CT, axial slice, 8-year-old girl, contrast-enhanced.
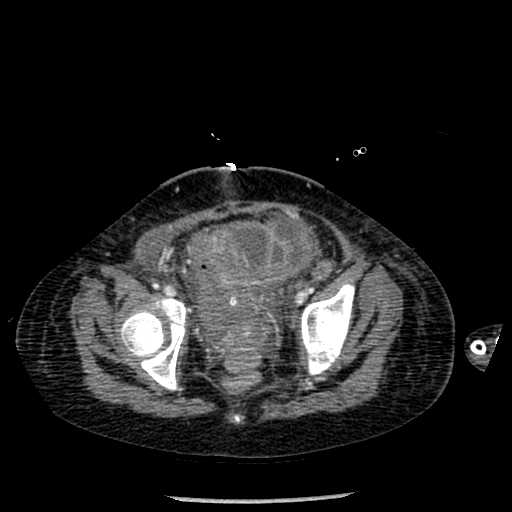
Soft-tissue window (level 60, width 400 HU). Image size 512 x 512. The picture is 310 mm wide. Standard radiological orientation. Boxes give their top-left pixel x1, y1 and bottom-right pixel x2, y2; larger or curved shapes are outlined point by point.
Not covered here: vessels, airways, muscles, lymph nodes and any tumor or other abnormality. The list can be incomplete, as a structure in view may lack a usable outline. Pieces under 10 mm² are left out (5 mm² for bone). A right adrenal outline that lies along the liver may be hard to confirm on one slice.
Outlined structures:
- Head of the right femur: outline [141, 312, 147, 312, 156, 317, 162, 327, 161, 345, 154, 352, 146, 355, 137, 355, 131, 352, 126, 347, 121, 334, 121, 328, 124, 322, 131, 315]
- Remaining bones: outline [169, 298, 181, 302, 186, 310, 183, 323, 184, 334, 179, 345, 180, 347, 175, 364, 174, 389, 167, 388, 160, 384, 141, 365, 144, 360, 149, 360, 165, 350, 172, 342, 170, 326, 173, 321, 162, 307, 162, 300]; outline [345, 284, 353, 287, 353, 297, 347, 331, 339, 354, 325, 369, 313, 374, 309, 370, 310, 354, 302, 337, 302, 314, 310, 304, 333, 297]
- Body surface (skin): outline [207, 166, 267, 166, 311, 178, 376, 220, 417, 253, 436, 276, 449, 300, 458, 341, 449, 379, 427, 409, 401, 427, 360, 443, 292, 457, 235, 459, 178, 455, 113, 441, 67, 422, 50, 407, 32, 379, 16, 342, 18, 317, 29, 295, 52, 269, 161, 183, 182, 172]